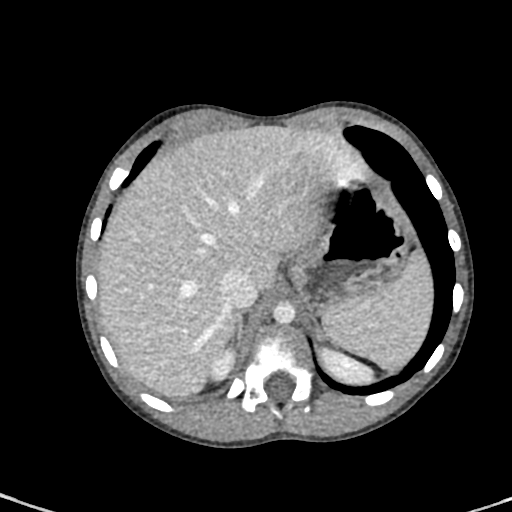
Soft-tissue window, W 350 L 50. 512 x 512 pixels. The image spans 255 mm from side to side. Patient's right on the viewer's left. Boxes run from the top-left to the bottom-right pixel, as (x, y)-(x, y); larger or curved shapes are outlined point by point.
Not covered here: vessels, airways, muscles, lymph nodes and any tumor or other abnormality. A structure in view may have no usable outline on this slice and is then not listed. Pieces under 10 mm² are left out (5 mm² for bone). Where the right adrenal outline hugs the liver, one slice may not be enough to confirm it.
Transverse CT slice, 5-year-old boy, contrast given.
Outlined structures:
Liver: outline (256, 127) (307, 129) (335, 136) (356, 152) (364, 164) (366, 177) (352, 176) (325, 193) (320, 203) (318, 235) (283, 255) (271, 287) (259, 289) (252, 276) (243, 269) (231, 269) (223, 274) (218, 287) (223, 298) (232, 305) (227, 343) (222, 352) (209, 362) (207, 378) (199, 391) (183, 397) (168, 396) (142, 384) (121, 367) (102, 326) (99, 278) (106, 235) (114, 212) (128, 188) (159, 156) (205, 134)
Right lung: outline (154, 143) (157, 145) (153, 154) (137, 174) (133, 178) (128, 180) (136, 159) (145, 149)
Right kidney: outline (228, 348) (233, 348) (236, 352) (233, 367) (222, 379) (215, 381) (210, 377) (210, 364) (214, 360) (220, 358)
Right adrenal gland: (232, 313)-(242, 348)
Spinal canal: outline (277, 374) (287, 375) (293, 383) (292, 393) (288, 397) (280, 400) (273, 398) (267, 392) (265, 386) (269, 378)
Stomach: outline (353, 179) (368, 182) (401, 224) (406, 235) (407, 253) (400, 270) (388, 283) (325, 309) (312, 310) (292, 284) (289, 265) (296, 255) (320, 237) (322, 205) (326, 195)
Left adrenal gland: outline (305, 311) (315, 317) (326, 337) (326, 340) (319, 340) (316, 333) (315, 324) (310, 317) (303, 314) (303, 312)
Left kidney: outline (322, 349) (328, 349) (338, 352) (364, 365) (371, 371) (371, 379) (366, 383) (349, 383) (341, 380) (325, 364) (321, 354)
Spleen: outline (419, 249) (424, 255) (432, 284) (428, 326) (410, 359) (396, 371) (388, 372) (373, 360) (333, 341) (325, 331) (322, 314) (393, 282) (410, 256)
Left lung: outline (353, 126) (384, 134) (409, 155) (441, 211) (447, 243) (453, 255) (451, 312) (441, 340) (421, 368) (405, 380) (371, 393) (344, 391) (329, 384) (323, 375) (350, 389) (367, 388) (399, 376) (428, 337) (436, 288) (428, 254) (412, 218) (394, 191) (392, 181) (378, 172) (366, 160) (362, 150) (346, 136) (345, 132)
Bones: (86, 276)-(96, 298); (90, 219)-(101, 239); (101, 338)-(116, 364); (110, 168)-(126, 188); (142, 394)-(169, 411); outline (274, 343) (281, 352) (289, 356) (291, 364) (295, 368) (302, 369) (308, 373) (309, 392) (304, 399) (294, 399) (292, 396) (296, 387) (295, 376) (285, 368) (278, 368) (271, 371) (263, 380) (263, 389) (266, 395) (265, 400) (257, 403) (251, 411) (248, 411) (243, 406) (245, 393) (241, 391) (231, 397) (229, 395) (230, 388) (235, 380) (243, 381) (248, 368) (259, 362) (258, 354) (261, 348); (366, 392)-(391, 405); (425, 346)-(443, 370); (427, 176)-(441, 197); (448, 231)-(459, 249); (453, 285)-(463, 309)
Skin surface: outline (336, 101) (373, 107) (405, 126) (432, 158) (454, 196) (467, 236) (473, 276) (469, 322) (454, 362) (405, 412) (376, 429) (348, 439) (283, 440) (248, 447) (211, 447) (181, 439) (155, 427) (128, 408) (106, 382) (89, 349) (78, 311) (75, 283) (78, 239) (88, 204) (104, 170) (138, 129) (171, 108) (208, 104) (270, 115)